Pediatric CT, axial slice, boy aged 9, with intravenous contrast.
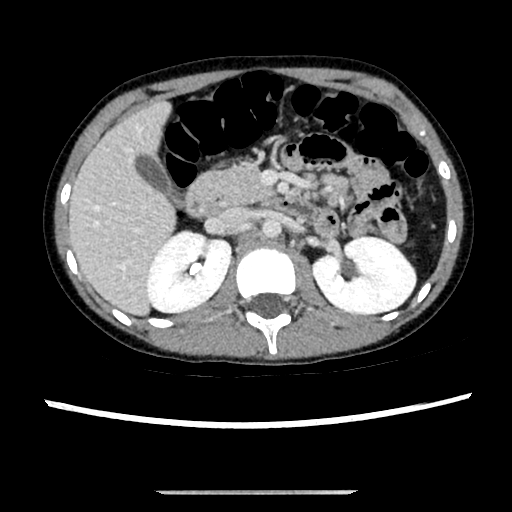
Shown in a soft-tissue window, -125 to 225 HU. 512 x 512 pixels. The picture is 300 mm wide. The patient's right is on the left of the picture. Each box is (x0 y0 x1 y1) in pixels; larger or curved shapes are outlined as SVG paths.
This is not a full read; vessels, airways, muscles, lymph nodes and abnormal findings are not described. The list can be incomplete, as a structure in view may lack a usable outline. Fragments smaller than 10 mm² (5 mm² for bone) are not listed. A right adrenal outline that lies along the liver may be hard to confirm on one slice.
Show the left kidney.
Outline M362 236L386 240L401 252L415 271L417 280L413 290L403 303L391 310L376 314L346 312L326 298L312 274V264L318 258L331 254L338 261L341 277L350 281L356 265L345 256L344 246Z.
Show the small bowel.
Outline M313 131L330 134L349 144L358 155L379 160L393 180H400L403 187L401 211L407 221L404 243L369 233L352 237L341 231L334 237H325L314 231L323 206L330 207L344 219L356 197L344 169L296 172L282 164L280 147Z.
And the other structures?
- Vertebral canal: (251 292 283 318)
- Liver: outline M163 100L170 102L171 109L161 131L158 152L138 151L131 158L135 174L171 206L175 217L172 233L156 250L146 268L144 292L150 311L141 317L109 303L87 280L70 241L68 208L76 174L102 136L141 109Z
- Gallbladder: outline M140 153H147L152 155L161 164L171 183L172 190L170 195H162L149 185L138 174L134 167V158Z
- Pancreas: (215 165 275 204)
- Duodenum: (185 170 226 219); outline M283 195L293 196L310 202L317 206L320 211L315 222L310 225L305 223L296 216L289 215L272 208L269 204V201L273 198Z
- Large bowel: outline M253 69L271 70L283 78L285 90L274 130L244 149H228L223 155L206 160L201 158L197 175L184 189L177 188L162 155L164 128L176 106L184 100L209 93L228 78Z; outline M301 83L319 86L324 93L347 90L364 103L374 101L389 107L398 117L401 127L414 136L429 157V169L420 187H416L399 164L388 167L376 156L360 154L352 139L344 140L324 130L309 116L298 117L289 102L291 92Z
- Right kidney: outline M182 230H191L208 239L227 242L230 245L229 266L219 287L199 305L181 312L158 311L151 304L146 290L148 269L161 247Z
- Bone: (61 184 70 203); (66 250 77 273); (112 309 131 325); (149 318 171 327); (236 248 295 298); outline M248 312L254 313L264 319H273L280 314L284 313L290 317L289 323L283 325L277 331L275 337V353L270 352L268 341L264 333L259 328L253 326L247 320L246 314Z; (383 312 397 320); (417 283 430 301); (439 161 450 178); (447 220 456 241)
- Body surface (skin): outline M282 54L337 56L373 64L399 79L435 117L461 158L473 200L471 250L459 282L445 303L402 340L370 353L313 365L263 367L189 363L142 353L120 343L73 304L56 279L48 259L42 222L44 198L60 152L94 105L111 90L136 76L206 58Z